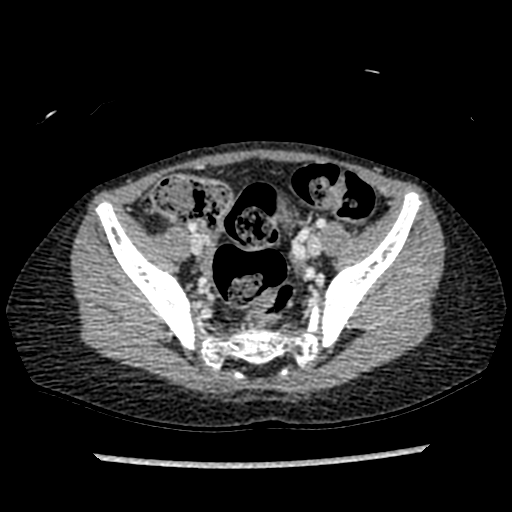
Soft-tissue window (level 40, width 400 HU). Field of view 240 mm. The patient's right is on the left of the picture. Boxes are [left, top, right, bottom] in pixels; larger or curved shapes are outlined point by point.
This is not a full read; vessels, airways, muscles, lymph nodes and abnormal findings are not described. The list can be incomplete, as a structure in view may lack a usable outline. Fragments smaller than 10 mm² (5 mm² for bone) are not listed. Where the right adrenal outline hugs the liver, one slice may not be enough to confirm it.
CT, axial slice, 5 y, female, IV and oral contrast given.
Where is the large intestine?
Outline 178,173 196,174 223,182 233,197 244,184 254,180 266,182 279,192 284,218 282,251 297,290 295,303 285,317 262,321 235,312 212,284 210,248 213,238 203,222 199,219 176,221 138,205 141,196 155,183; outline 315,161 338,162 369,179 375,188 377,198 373,215 360,224 351,225 322,216 303,206 290,190 290,178 297,167.
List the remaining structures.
- Bones: outline 103,202 111,205 117,221 135,248 149,263 173,277 183,291 190,306 189,313 193,324 192,349 181,342 114,255 96,211; outline 250,330 255,330 258,333 266,331 291,336 299,338 301,342 304,341 304,334 311,334 317,339 317,352 312,359 306,360 303,364 300,364 294,356 280,354 258,363 236,355 228,355 218,368 206,363 201,350 202,343 207,337 219,342 226,342 228,339; [308, 305, 318, 331]; outline 410,192 417,195 420,203 401,249 362,296 333,342 328,346 322,345 324,336 322,318 326,305 326,292 332,280 343,269 359,263 377,248 396,222 405,196
- Skin surface: outline 252,140 310,144 401,170 429,184 457,210 489,252 505,295 505,310 492,351 474,376 421,403 380,416 319,425 257,423 233,427 188,427 141,420 57,393 35,380 16,343 8,316 8,299 25,262 64,213 96,186 134,169 195,148